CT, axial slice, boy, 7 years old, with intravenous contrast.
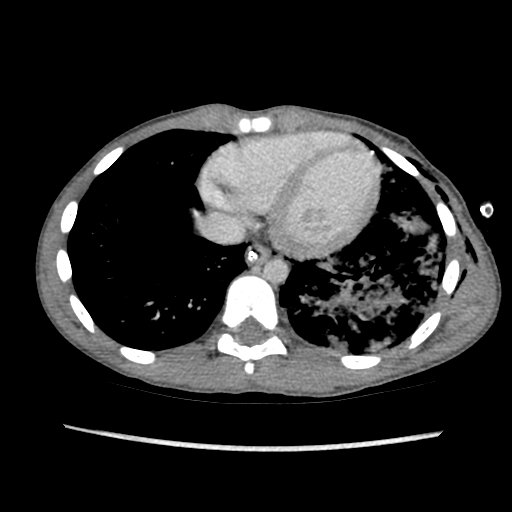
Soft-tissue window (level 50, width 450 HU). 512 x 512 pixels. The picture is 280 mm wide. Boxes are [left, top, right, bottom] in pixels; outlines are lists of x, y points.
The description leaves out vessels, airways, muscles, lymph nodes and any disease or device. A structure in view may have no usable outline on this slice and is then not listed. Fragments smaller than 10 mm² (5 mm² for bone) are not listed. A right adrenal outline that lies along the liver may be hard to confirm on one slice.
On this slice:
- Vertebral canal: [237, 321, 263, 345]
- Right lung: outline 173,129 218,132 232,137 201,165 194,185 202,207 191,207 189,212 197,235 222,246 245,244 243,257 246,268 228,284 219,312 199,337 167,349 138,349 119,343 94,322 72,282 67,239 78,213 78,204 92,181 129,147
- Left lung: outline 363,137 371,140 398,167 425,187 434,201 447,237 448,252 437,299 410,337 390,349 377,348 355,355 298,341 283,323 276,290 287,275 289,258 328,255 351,240 371,215 378,199 381,166 361,140
- Heart: outline 310,130 342,132 362,142 377,163 380,185 370,217 350,240 330,253 300,259 277,251 214,213 202,200 199,180 210,155 229,142 256,135
- Esophagus: [245, 244, 265, 265]
- Bone: [56, 250, 71, 280]; [61, 202, 77, 231]; outline 71,296 74,296 88,313 92,321 93,331 90,331 80,321 74,312 70,303; [94, 148, 121, 173]; [121, 347, 153, 364]; outline 224,334 228,334 231,336 232,339 239,345 244,345 248,347 260,345 275,336 283,344 285,352 277,354 268,354 259,359 254,359 251,357 247,360 242,360 237,356 225,353 218,348 218,340; [223, 276, 277, 329]; [238, 117, 270, 131]; [244, 363, 253, 373]; [342, 355, 379, 369]; outline 383,148 392,150 402,156 416,169 417,174 413,175 401,168 386,154; outline 435,313 439,313 440,315 437,325 427,337 415,347 411,348 409,346 412,342 411,338 413,334 429,317; outline 439,203 443,204 452,215 455,225 455,232 452,235 449,235 444,230 437,210 437,206; [442, 260, 459, 293]
- Body surface (skin): outline 205,104 226,104 245,109 303,106 355,116 407,139 433,169 483,213 483,231 501,283 499,308 490,327 470,347 444,363 397,381 336,397 201,394 165,389 121,375 76,348 49,319 36,285 38,239 53,202 71,178 117,137 155,118